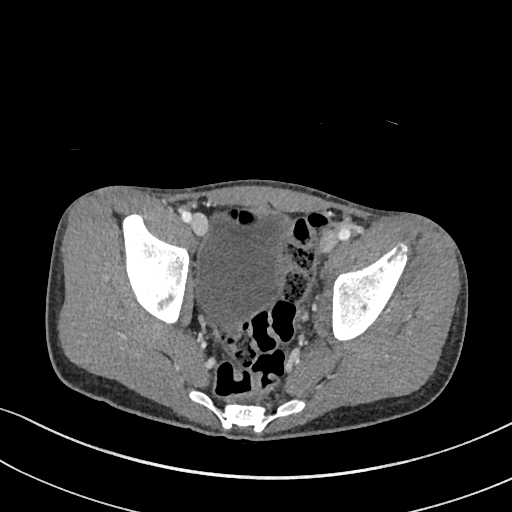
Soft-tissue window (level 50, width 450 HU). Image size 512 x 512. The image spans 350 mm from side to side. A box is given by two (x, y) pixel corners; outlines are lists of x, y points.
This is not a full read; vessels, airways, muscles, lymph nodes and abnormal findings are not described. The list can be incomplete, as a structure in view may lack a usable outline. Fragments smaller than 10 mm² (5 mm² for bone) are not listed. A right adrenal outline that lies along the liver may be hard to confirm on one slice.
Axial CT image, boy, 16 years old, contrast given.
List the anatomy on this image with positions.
Urinary bladder at outline (267, 210) (283, 212) (290, 217) (278, 251) (279, 289) (268, 305) (228, 330) (196, 301) (198, 251) (213, 213) (235, 226) (246, 228) (253, 226). Rectum at outline (222, 359) (230, 359) (240, 368) (250, 371) (259, 395) (259, 400) (257, 402) (230, 402) (218, 399) (212, 394) (214, 371) (217, 363). Small intestine at outline (229, 206) (244, 206) (254, 208) (259, 212) (258, 218) (254, 223) (250, 225) (238, 225) (225, 218) (217, 211) (220, 208). Large intestine: outline (310, 211) (324, 212) (334, 220) (319, 234) (315, 279) (287, 355) (285, 374) (274, 390) (261, 400) (252, 371) (236, 363) (223, 349) (219, 330) (232, 332) (276, 299) (281, 288) (279, 254) (284, 236) (293, 218). The bones are at outline (132, 214) (141, 217) (146, 229) (154, 237) (187, 252) (188, 270) (184, 293) (178, 317) (174, 322) (166, 322) (150, 313) (137, 300) (132, 289) (126, 269) (123, 231) (123, 221); outline (193, 391) (207, 396) (215, 409) (221, 414) (225, 412) (225, 409) (228, 405) (235, 404) (242, 406) (261, 407) (264, 409) (264, 417) (261, 420) (263, 422) (268, 417) (275, 415) (278, 411) (278, 408) (288, 402) (296, 400) (303, 402) (304, 405) (297, 412) (278, 416) (270, 420) (259, 432) (254, 430) (253, 425) (241, 426) (233, 423) (229, 428) (225, 428) (222, 425) (220, 418) (211, 409) (190, 397) (190, 393); outline (401, 242) (408, 246) (410, 253) (385, 305) (360, 334) (347, 340) (339, 340) (334, 335) (332, 327) (335, 281) (341, 274) (371, 265). Skin surface at outline (234, 180) (289, 182) (362, 206) (417, 214) (434, 222) (450, 236) (465, 267) (467, 319) (455, 368) (444, 388) (431, 402) (413, 413) (357, 431) (257, 443) (240, 438) (210, 437) (161, 425) (83, 395) (59, 378) (52, 366) (46, 341) (46, 292) (56, 230) (68, 207) (81, 196) (109, 186) (191, 188).